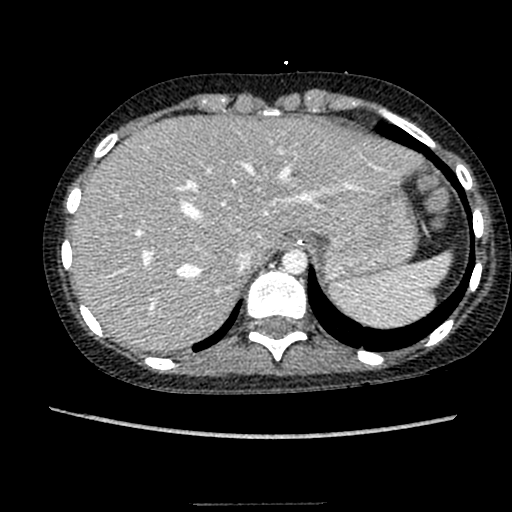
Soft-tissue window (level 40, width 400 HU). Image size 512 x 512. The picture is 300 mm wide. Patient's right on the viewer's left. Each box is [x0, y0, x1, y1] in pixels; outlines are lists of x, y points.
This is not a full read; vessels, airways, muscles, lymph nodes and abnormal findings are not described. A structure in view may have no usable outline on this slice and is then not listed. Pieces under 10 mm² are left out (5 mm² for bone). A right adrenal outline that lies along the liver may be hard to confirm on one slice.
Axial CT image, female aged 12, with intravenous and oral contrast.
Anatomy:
| Structure | Location |
|---|---|
| Spinal canal | outline 273,316 281,316 289,321 290,327 287,334 281,337 273,337 266,335 262,332 262,321 266,318 |
| Right lung | outline 234,313 234,319 228,329 214,343 202,349 196,348 198,344 215,334 |
| Left lung | outline 468,271 465,290 451,312 418,340 393,349 376,351 367,349 363,345 355,347 336,338 324,328 316,316 308,295 308,277 312,273 326,299 346,318 363,328 396,330 411,326 432,313 455,292; outline 380,124 389,124 392,126 396,126 418,142 425,145 453,173 459,185 462,188 463,195 462,196 459,193 443,171 431,159 421,151 387,137 379,131 378,126 |
| Esophagus | [291, 236, 305, 248] |
| Liver | outline 184,115 310,118 399,144 419,153 424,166 382,196 347,229 326,236 306,232 288,235 248,279 217,329 186,347 149,353 118,340 91,311 76,279 72,232 86,184 106,156 142,128 |
| Spleen | outline 443,252 451,252 452,256 447,273 433,292 435,303 425,315 409,323 390,328 372,327 342,310 328,291 327,286 332,280 413,264 |
| Stomach | outline 399,189 407,196 417,223 418,240 411,256 388,267 326,279 320,268 316,248 306,241 311,238 332,238 354,228 382,199 |
| Large intestine | outline 422,171 428,171 437,174 440,183 447,189 449,193 449,202 445,217 445,225 444,228 438,232 434,231 430,225 432,215 428,212 426,208 424,199 416,182 418,174 |
| Skeleton | [62, 242, 71, 267]; [66, 189, 80, 211]; [80, 306, 101, 334]; [96, 134, 116, 156]; [146, 358, 172, 369]; outline 269,272 287,274 300,283 305,295 305,310 300,317 280,314 255,317 249,313 248,295 250,288 261,275; outline 252,332 257,332 276,340 281,339 293,332 301,332 305,335 305,337 303,339 295,340 290,343 283,350 281,356 277,359 266,346 250,338 250,334; [266, 111, 277, 115]; [358, 351, 381, 364]; outline 384,112 388,112 412,124 425,134 431,140 432,144 429,145 421,141 391,121 384,114; [429, 321, 451, 344]; [456, 166, 471, 188]; [470, 264, 481, 289]; [473, 211, 483, 236] |
| Outer skin contour | outline 292,70 347,72 390,82 426,102 461,135 487,171 510,222 510,300 499,322 476,349 458,361 416,377 343,389 256,395 170,393 133,385 101,371 70,338 52,300 44,273 44,222 52,195 68,163 113,110 149,86 192,74 239,72 267,75 |